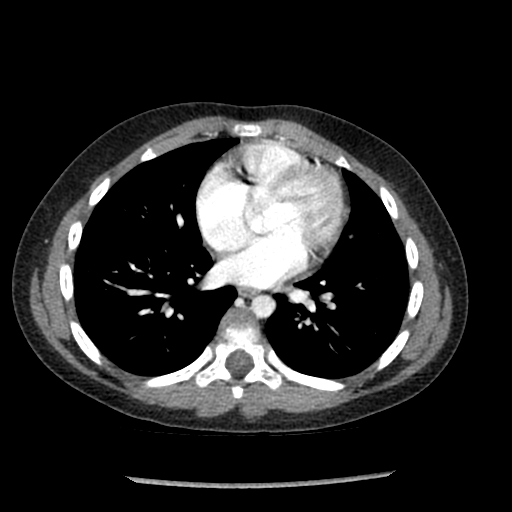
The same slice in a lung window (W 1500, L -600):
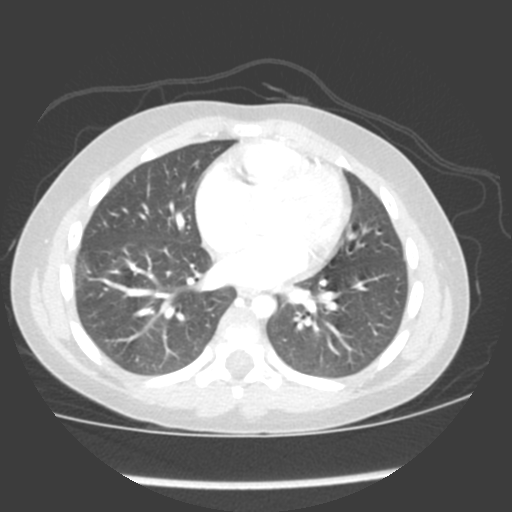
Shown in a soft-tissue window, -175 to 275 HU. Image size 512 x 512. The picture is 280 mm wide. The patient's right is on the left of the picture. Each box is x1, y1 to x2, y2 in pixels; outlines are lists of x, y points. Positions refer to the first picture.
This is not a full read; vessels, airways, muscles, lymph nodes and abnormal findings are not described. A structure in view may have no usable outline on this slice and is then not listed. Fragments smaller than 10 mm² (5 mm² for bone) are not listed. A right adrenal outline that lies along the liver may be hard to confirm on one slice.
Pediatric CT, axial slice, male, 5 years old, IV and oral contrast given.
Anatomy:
[{"structure": "spinal canal", "location": ["outline [237, 352, 247, 354, 252, 360, 251, 368, 242, 375, 233, 374, 227, 367, 228, 359, 230, 356]"]},
{"structure": "right lung", "location": ["outline [224, 139, 235, 142, 207, 167, 195, 192, 195, 221, 201, 245, 211, 264, 205, 272, 195, 271, 185, 281, 198, 292, 231, 286, 236, 295, 220, 317, 214, 334, 192, 361, 174, 371, 156, 375, 128, 371, 100, 349, 78, 316, 74, 273, 84, 229, 98, 203, 138, 165, 189, 144] with a hole [178, 212, 185, 220, 180, 229, 175, 223] with a hole [128, 260, 145, 271, 149, 267, 154, 279, 134, 273, 127, 264] with a hole [104, 278, 127, 287, 172, 293, 174, 310, 182, 313, 184, 319, 180, 321, 174, 315, 166, 318, 160, 314, 161, 298, 128, 296, 107, 285, 102, 281] with a hole [142, 307, 151, 307, 154, 313, 139, 316, 136, 312]"]},
{"structure": "left lung", "location": ["outline [345, 172, 354, 174, 380, 200, 391, 221, 407, 268, 407, 298, 397, 332, 368, 365, 350, 375, 325, 377, 303, 373, 286, 363, 270, 342, 266, 323, 278, 308, 278, 296, 292, 305, 300, 304, 306, 310, 306, 315, 295, 312, 293, 320, 298, 330, 305, 326, 310, 326, 316, 333, 320, 330, 311, 317, 316, 313, 318, 303, 329, 311, 338, 307, 334, 292, 321, 290, 313, 295, 299, 283, 324, 266, 344, 234, 349, 240, 356, 236, 350, 229, 352, 199] with a hole [326, 322, 338, 330, 339, 338, 329, 329]"]},
{"structure": "heart", "location": ["outline [254, 140, 287, 144, 326, 163, 339, 178, 344, 195, 343, 223, 325, 259, 297, 279, 274, 287, 250, 285, 226, 270, 204, 242, 196, 214, 198, 191, 211, 166, 231, 148]"]},
{"structure": "esophagus", "location": ["x1=238 y1=287 x2=255 y2=298"]},
{"structure": "bones", "location": ["outline [62, 266, 68, 266, 71, 272, 72, 293, 68, 298, 66, 298, 63, 295, 60, 289, 59, 274]", "x1=68 y1=222 x2=81 y2=248", "outline [72, 323, 77, 324, 81, 328, 96, 348, 99, 362, 96, 362, 90, 358, 80, 347, 72, 333]", "x1=90 y1=179 x2=109 y2=204", "x1=142 y1=148 x2=155 y2=160", "outline [208, 347, 211, 350, 211, 357, 189, 378, 165, 386, 149, 385, 148, 383, 154, 378, 176, 372, 188, 366, 195, 361]", "outline [247, 325, 254, 327, 255, 340, 252, 343, 262, 347, 263, 360, 280, 376, 280, 384, 273, 389, 260, 380, 246, 380, 245, 377, 255, 365, 253, 358, 244, 349, 236, 348, 226, 356, 224, 362, 224, 366, 229, 372, 229, 377, 227, 379, 216, 378, 204, 386, 199, 386, 196, 383, 196, 376, 214, 362, 216, 358, 216, 347, 220, 344, 227, 345, 230, 341, 226, 331, 228, 329, 241, 331, 246, 328]", "x1=232 y1=386 x2=242 y2=398", "outline [237, 124, 257, 124, 261, 127, 262, 132, 257, 138, 242, 136, 238, 132, 236, 133, 233, 130, 235, 125]", "outline [270, 350, 273, 351, 279, 362, 290, 370, 307, 376, 330, 380, 340, 384, 341, 387, 336, 390, 320, 390, 311, 386, 301, 384, 292, 379, 289, 379, 268, 359, 268, 354]", "x1=336 y1=157 x2=349 y2=167", "outline [402, 332, 407, 332, 408, 334, 403, 347, 388, 364, 381, 368, 379, 367, 382, 355]", "x1=380 y1=188 x2=397 y2=217", "x1=406 y1=239 x2=418 y2=267", "outline [417, 282, 420, 283, 422, 286, 423, 295, 417, 312, 414, 315, 411, 315, 408, 311, 408, 304, 412, 288, 414, 284]"]},
{"structure": "skin surface", "location": ["outline [186, 102, 246, 106, 287, 104, 317, 109, 372, 133, 397, 150, 414, 167, 455, 236, 465, 267, 468, 295, 467, 317, 459, 344, 443, 370, 424, 389, 379, 413, 314, 432, 232, 435, 168, 427, 130, 417, 68, 385, 39, 359, 20, 328, 12, 299, 14, 260, 31, 215, 64, 169, 104, 132, 142, 112]"]}]